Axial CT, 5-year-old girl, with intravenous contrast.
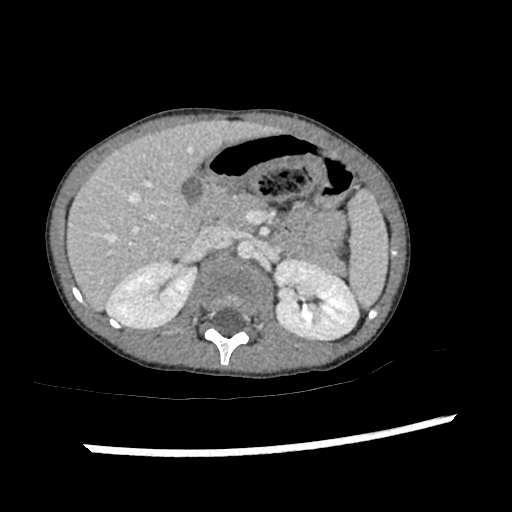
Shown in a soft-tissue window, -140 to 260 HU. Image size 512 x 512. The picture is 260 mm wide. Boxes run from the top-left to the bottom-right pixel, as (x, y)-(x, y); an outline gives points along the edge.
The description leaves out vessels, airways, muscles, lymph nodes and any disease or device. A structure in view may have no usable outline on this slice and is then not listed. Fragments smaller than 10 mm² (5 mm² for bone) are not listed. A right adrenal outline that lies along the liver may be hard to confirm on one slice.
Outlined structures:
- Liver: outline (202, 120) (241, 120) (284, 129) (228, 141) (187, 173) (179, 182) (177, 191) (191, 208) (195, 234) (189, 245) (176, 257) (150, 261) (125, 273) (109, 291) (103, 309) (96, 309) (82, 291) (68, 256) (67, 222) (74, 198) (99, 164) (121, 145) (154, 130)
- Right kidney: outline (155, 262) (197, 267) (197, 275) (186, 302) (171, 319) (155, 327) (134, 328) (118, 322) (105, 309) (111, 291) (124, 276) (136, 268)
- Gallbladder: (179, 174)-(207, 204)
- Duodenum: outline (203, 169) (205, 169) (215, 178) (231, 182) (232, 187) (230, 193) (220, 203) (217, 209) (215, 219) (208, 225) (196, 228) (192, 207) (198, 204) (206, 196) (209, 190) (208, 184) (201, 174) (201, 171)
- Stomach: outline (275, 132) (298, 134) (343, 156) (357, 175) (356, 184) (348, 197) (334, 207) (316, 205) (314, 197) (322, 182) (323, 173) (319, 164) (308, 158) (274, 161) (241, 179) (224, 179) (207, 169) (208, 160) (221, 146)
- Spinal canal: (212, 307)-(245, 335)
- Pancreas: outline (235, 192) (246, 192) (254, 194) (260, 197) (269, 206) (262, 210) (250, 208) (245, 212) (245, 220) (253, 227) (253, 231) (250, 233) (217, 223) (218, 210) (222, 202) (228, 196); (321, 253)-(345, 275)
- Large intestine: (248, 160)-(321, 201)
- Small intestine: outline (298, 200) (306, 200) (318, 208) (340, 209) (345, 213) (349, 235) (343, 254) (329, 251) (318, 263) (315, 263) (284, 257) (268, 240) (270, 227) (277, 212) (290, 209)
- Left kidney: outline (284, 259) (315, 264) (338, 275) (357, 303) (359, 318) (355, 325) (330, 340) (309, 339) (285, 328) (276, 317) (279, 286) (275, 279) (276, 266)
- Spleen: outline (362, 186) (369, 188) (377, 202) (385, 224) (388, 244) (383, 287) (375, 302) (367, 308) (358, 301) (349, 281) (352, 227) (348, 208) (351, 197)
- Bones: (72, 288)-(82, 301); (110, 319)-(119, 327); outline (210, 328) (214, 329) (220, 335) (228, 339) (237, 333) (244, 332) (248, 337) (248, 340) (244, 344) (241, 343) (237, 345) (231, 352) (227, 364) (222, 364) (220, 359) (220, 351) (218, 347) (211, 340) (206, 339) (205, 337) (206, 331)
- Skin surface: outline (176, 108) (266, 108) (300, 114) (348, 139) (384, 170) (397, 191) (407, 220) (409, 267) (393, 314) (364, 350) (331, 369) (284, 377) (250, 379) (167, 371) (122, 357) (93, 338) (73, 319) (56, 289) (46, 252) (46, 221) (54, 193) (69, 167) (92, 146) (137, 120)